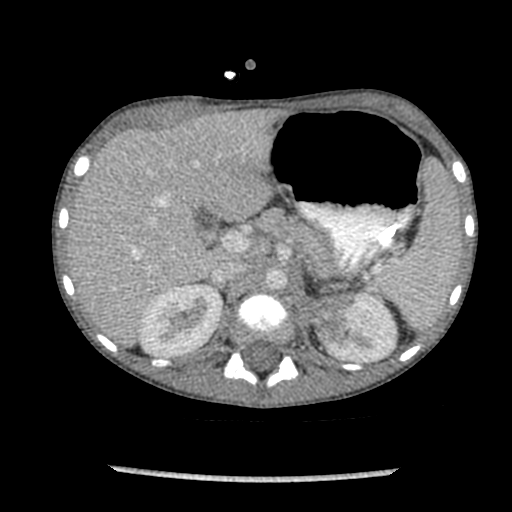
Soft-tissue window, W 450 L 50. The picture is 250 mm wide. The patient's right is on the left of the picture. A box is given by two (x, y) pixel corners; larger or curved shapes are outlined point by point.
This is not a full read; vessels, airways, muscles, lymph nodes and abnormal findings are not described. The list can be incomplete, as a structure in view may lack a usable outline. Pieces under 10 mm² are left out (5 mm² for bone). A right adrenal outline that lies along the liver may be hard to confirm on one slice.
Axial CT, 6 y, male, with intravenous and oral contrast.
Outlined structures:
Spinal canal: (243, 339)-(278, 371)
Liver: outline (262, 108) (281, 112) (269, 131) (263, 156) (271, 195) (256, 210) (238, 219) (219, 215) (201, 204) (195, 205) (190, 210) (189, 219) (223, 250) (220, 267) (200, 281) (173, 283) (150, 293) (139, 309) (135, 345) (119, 344) (92, 320) (74, 281) (68, 236) (79, 181) (99, 151) (126, 129) (163, 129) (214, 114); 70.6 cm²
Gallbladder: (192, 209)-(212, 230)
Spleen: outline (428, 156) (440, 162) (459, 192) (463, 250) (457, 276) (440, 316) (428, 329) (420, 332) (412, 328) (400, 310) (377, 290) (374, 277) (399, 259) (414, 241) (424, 210) (424, 170); 19.4 cm²
Stomach: outline (338, 108) (360, 108) (383, 114) (413, 134) (423, 149) (420, 207) (416, 218) (390, 249) (365, 267) (344, 276) (336, 274) (335, 251) (329, 237) (278, 198) (266, 163) (270, 136) (285, 115) (298, 110); 44.7 cm²
Pancreas: outline (285, 220) (307, 224) (314, 228) (328, 241) (333, 252) (333, 271) (328, 278) (322, 278) (315, 271) (305, 253) (298, 246) (269, 231) (268, 228) (270, 226); 4.3 cm²
Right kidney: outline (187, 286) (204, 286) (218, 294) (221, 308) (213, 331) (198, 346) (179, 355) (162, 356) (147, 352) (141, 343) (141, 324) (146, 307) (157, 296); 10.6 cm²
Left kidney: outline (357, 294) (365, 294) (381, 301) (389, 308) (395, 321) (396, 345) (379, 361) (342, 361) (321, 349) (316, 340) (313, 327) (316, 316); 10.7 cm²
Bones: (59, 209)-(68, 227); (63, 276)-(74, 294); (74, 157)-(89, 175); (98, 334)-(116, 351); (153, 359)-(168, 366); outline (234, 354) (239, 355) (243, 363) (243, 367) (255, 377) (256, 381) (254, 383) (243, 378) (230, 378) (224, 374) (225, 368); (239, 294)-(285, 329); outline (285, 357) (288, 357) (291, 360) (297, 372) (297, 375) (290, 379) (280, 380) (273, 385) (269, 386) (269, 378) (279, 370) (279, 365); (345, 365)-(359, 369); (400, 345)-(419, 360); (450, 286)-(460, 304); (452, 161)-(465, 181); (465, 215)-(474, 235)
Skin surface: outline (354, 88) (388, 92) (416, 106) (455, 147) (471, 177) (477, 211) (477, 248) (473, 270) (461, 306) (435, 346) (400, 375) (358, 395) (312, 405) (271, 409) (235, 407) (177, 395) (131, 375) (107, 359) (84, 336) (72, 318) (58, 288) (52, 259) (52, 212) (56, 194) (68, 161) (84, 139) (114, 111) (148, 98) (189, 94) (219, 99) (288, 99)